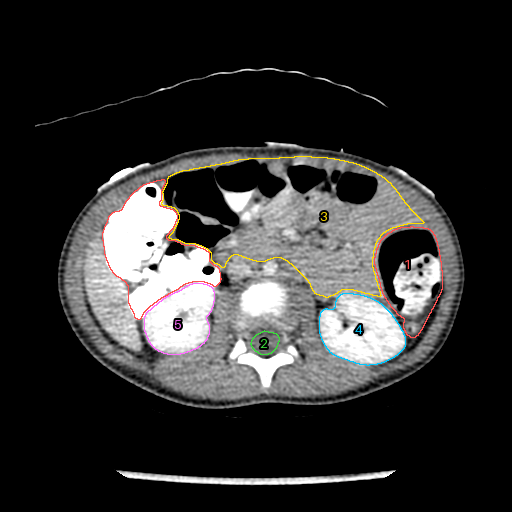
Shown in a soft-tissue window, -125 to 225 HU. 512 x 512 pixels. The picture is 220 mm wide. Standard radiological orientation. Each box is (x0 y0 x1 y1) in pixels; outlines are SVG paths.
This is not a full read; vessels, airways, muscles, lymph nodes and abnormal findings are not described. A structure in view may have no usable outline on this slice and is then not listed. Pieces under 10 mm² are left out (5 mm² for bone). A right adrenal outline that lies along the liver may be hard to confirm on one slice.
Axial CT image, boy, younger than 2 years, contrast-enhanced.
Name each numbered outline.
1: large intestine
2: spinal canal
3: small intestine
4: left kidney
5: right kidney
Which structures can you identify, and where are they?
Spinal canal: (250 330 279 354)
Liver: outline M96 232L100 234L103 257L108 269L126 286V300L139 339L138 350L132 349L112 337L99 322L89 302L85 286V261L88 248Z
Small intestine: outline M294 156L334 158L376 172L391 183L424 222L393 227L377 240L372 266L380 296L342 289L325 297L314 293L308 281L280 257L256 261L234 254L221 267L211 260V253L206 248L168 237L179 218L173 207L161 204L168 176L182 170L238 159Z
Large intestine: outline M161 179L165 183L159 204L177 214L175 224L166 237L208 251L209 260L219 268L221 279L216 286L203 281L186 283L159 299L137 319L128 303V286L108 265L102 232L108 216L120 210L135 190Z; outline M410 226L428 228L433 232L442 270L441 292L415 337L406 334L404 319L384 297L374 264L380 240L394 229Z
Right kidney: outline M192 283L207 284L214 291L213 306L206 317L209 324L207 339L197 348L180 354L158 351L148 341L144 331V316L163 298Z
Left kidney: outline M342 293L364 295L381 303L403 331L404 348L384 362L369 365L355 363L329 352L319 333V316L323 309H332L336 298Z
Skeleton: outline M239 340L243 342L246 348L244 352L245 353H252L263 359L271 358L279 353H288L289 352L287 350L290 346L294 348L296 355L292 356V362L277 367L271 375L269 385L264 386L262 384L259 373L253 366L246 363H239L237 357L232 358L230 356L236 343Z; (241 282 283 315)
Outer skin contour: outline M271 143L342 152L397 168L418 180L434 195L453 226L464 272L457 313L442 346L426 364L400 381L357 399L326 405L194 408L158 397L112 372L76 336L60 300V255L76 217L105 182L125 169L199 150L247 149Z